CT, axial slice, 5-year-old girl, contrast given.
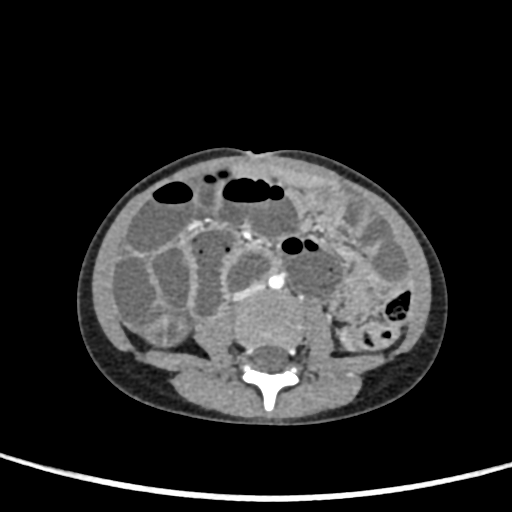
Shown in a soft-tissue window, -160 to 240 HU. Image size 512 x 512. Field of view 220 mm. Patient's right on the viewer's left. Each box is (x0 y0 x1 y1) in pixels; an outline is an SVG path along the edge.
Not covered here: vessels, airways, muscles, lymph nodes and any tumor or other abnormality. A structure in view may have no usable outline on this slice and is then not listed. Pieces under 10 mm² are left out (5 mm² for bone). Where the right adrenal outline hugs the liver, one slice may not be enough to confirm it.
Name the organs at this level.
Small intestine and large intestine.
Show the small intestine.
Outline M234 163L276 165L336 182L366 198L392 221L409 256L412 272L402 285L381 300L377 317L347 322L354 307L350 287L337 285L326 302L317 305L306 301L292 289L284 272L276 271L262 289L236 299L218 317L200 321L175 347H155L124 326L114 308L110 278L122 234L136 207L165 182Z.
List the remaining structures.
- Large intestine: outline M340 286L347 288L352 298L351 309L342 322L337 321L328 313V305L330 300L335 290Z; outline M411 279L414 281L415 288L413 303L409 317L401 327L399 338L390 347L382 350L365 353H351L344 350L338 339L339 328L376 320L383 323L384 321L380 315L383 302Z
- Bones: outline M245 366H248L250 369L258 372L270 375L282 374L294 368V373L298 380L294 384L284 385L281 387L275 395L273 407L270 410H267L264 406V396L261 389L256 384L244 380L243 375L245 373Z
- Skin surface: outline M215 148L300 150L330 158L376 183L417 223L441 266L447 313L443 337L433 362L407 392L376 409L332 424L241 425L179 415L146 405L116 387L97 367L82 338L77 314L78 279L92 238L113 206L136 184L180 158Z